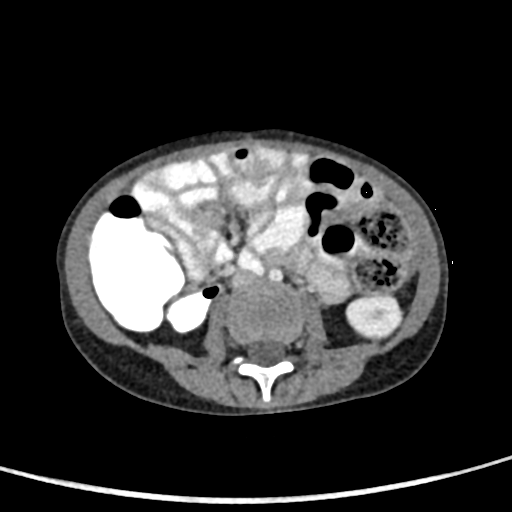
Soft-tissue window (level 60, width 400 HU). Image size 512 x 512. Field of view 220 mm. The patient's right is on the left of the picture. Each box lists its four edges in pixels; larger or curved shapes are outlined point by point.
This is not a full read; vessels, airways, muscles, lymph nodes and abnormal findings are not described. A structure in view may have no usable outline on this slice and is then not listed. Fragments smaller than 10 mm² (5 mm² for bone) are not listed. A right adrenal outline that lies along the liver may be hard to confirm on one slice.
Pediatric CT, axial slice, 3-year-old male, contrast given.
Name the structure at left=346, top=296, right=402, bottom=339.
Left kidney.
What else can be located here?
Large intestine: outline (122, 192) (130, 193) (139, 202) (144, 226) (162, 233) (169, 240) (183, 270) (183, 294) (195, 292) (215, 281) (223, 286) (223, 292) (210, 302) (201, 323) (187, 332) (174, 330) (166, 318) (153, 330) (132, 331) (112, 318) (94, 291) (88, 258) (90, 236) (105, 206); outline (381, 202) (390, 202) (404, 216) (412, 235) (413, 260) (407, 277) (397, 290) (391, 293) (361, 294) (355, 288) (351, 268) (352, 261) (361, 248) (357, 222) (363, 211)
Small intestine: outline (242, 145) (336, 158) (363, 173) (382, 192) (383, 199) (363, 209) (356, 218) (359, 249) (350, 261) (354, 292) (342, 303) (322, 300) (310, 281) (287, 269) (269, 266) (260, 277) (241, 271) (238, 253) (246, 227) (246, 214) (242, 209) (230, 212) (223, 224) (232, 259) (213, 271) (195, 290) (184, 291) (186, 274) (172, 241) (165, 232) (146, 225) (144, 209) (130, 185) (142, 174) (168, 162)
Skeleton: outline (283, 361) (290, 362) (293, 368) (288, 372) (279, 374) (273, 380) (269, 388) (268, 401) (264, 400) (262, 388) (258, 381) (251, 375) (242, 374) (238, 370) (243, 363) (255, 364) (260, 367) (267, 368)
Outer skin contour: outline (272, 128) (303, 132) (366, 154) (398, 174) (426, 203) (439, 227) (448, 266) (445, 320) (431, 355) (411, 377) (384, 392) (284, 413) (194, 413) (141, 399) (117, 387) (83, 357) (63, 320) (56, 258) (60, 235) (70, 213) (104, 174) (148, 149) (210, 131)